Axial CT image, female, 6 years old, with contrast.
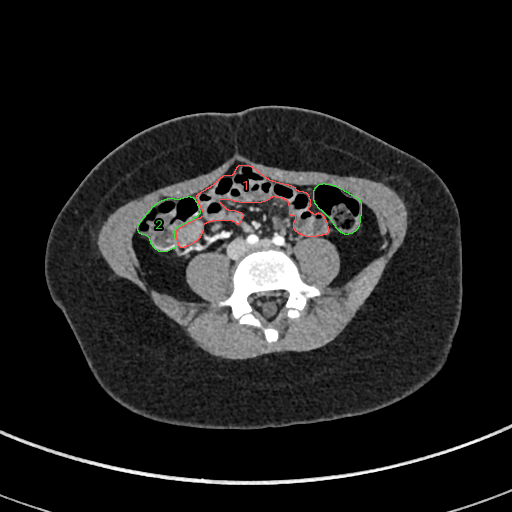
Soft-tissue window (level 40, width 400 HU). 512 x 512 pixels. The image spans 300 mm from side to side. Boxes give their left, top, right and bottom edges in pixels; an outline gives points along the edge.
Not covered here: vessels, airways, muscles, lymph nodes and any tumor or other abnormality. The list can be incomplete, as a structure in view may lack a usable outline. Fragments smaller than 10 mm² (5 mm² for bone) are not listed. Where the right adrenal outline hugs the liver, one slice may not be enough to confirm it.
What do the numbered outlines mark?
1: small intestine
2: large intestine
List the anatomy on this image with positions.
Large intestine: outline (187, 196) (195, 199) (200, 213) (175, 229) (174, 237) (176, 246) (174, 248) (167, 251) (158, 251) (152, 246) (146, 235) (138, 232) (137, 226) (139, 222) (157, 202) (167, 198) (179, 199); left=313, top=183, right=361, bottom=234
Small intestine: outline (238, 165) (252, 166) (270, 180) (306, 192) (311, 204) (308, 209) (314, 214) (318, 212) (324, 216) (328, 232) (305, 236) (295, 231) (295, 216) (289, 214) (288, 202) (281, 197) (273, 196) (261, 202) (220, 199) (227, 209) (243, 214) (241, 221) (238, 224) (231, 220) (209, 221) (203, 225) (202, 233) (196, 241) (180, 247) (176, 230) (203, 215) (196, 195) (223, 175) (231, 175)
Bones: outline (268, 251) (283, 253) (295, 266) (301, 281) (314, 287) (319, 294) (307, 296) (302, 309) (297, 311) (299, 315) (293, 318) (288, 315) (288, 312) (295, 308) (286, 306) (290, 294) (286, 289) (252, 292) (246, 299) (251, 308) (249, 313) (259, 322) (259, 325) (242, 324) (240, 319) (234, 316) (232, 307) (229, 304) (221, 303) (225, 302) (234, 291) (234, 274) (240, 262) (252, 254); left=264, top=329, right=277, bottom=341
Skin surface: outline (266, 105) (306, 108) (343, 120) (417, 158) (442, 180) (457, 208) (462, 242) (463, 299) (453, 345) (440, 370) (422, 387) (391, 405) (361, 415) (315, 424) (259, 429) (195, 428) (148, 419) (119, 404) (99, 385) (54, 302) (45, 275) (45, 252) (50, 231) (61, 209) (89, 172) (137, 133) (188, 114) (233, 112)